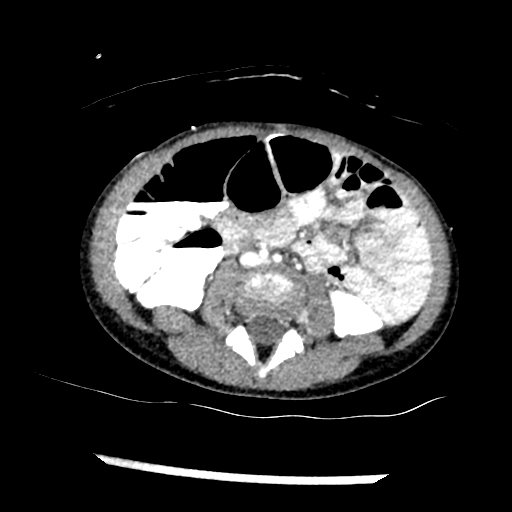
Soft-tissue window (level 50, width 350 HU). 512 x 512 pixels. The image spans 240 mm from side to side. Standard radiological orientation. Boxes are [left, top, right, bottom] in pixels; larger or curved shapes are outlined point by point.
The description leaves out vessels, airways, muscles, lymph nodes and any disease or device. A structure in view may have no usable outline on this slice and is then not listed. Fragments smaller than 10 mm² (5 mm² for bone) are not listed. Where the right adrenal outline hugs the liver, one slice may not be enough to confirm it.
Transverse CT slice, boy, 3 years old, contrast-enhanced.
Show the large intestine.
Outline 227,134 254,134 260,138 293,134 311,138 330,148 331,171 310,191 290,196 265,211 243,212 230,202 212,220 223,236 224,254 205,284 199,307 194,311 172,305 144,308 124,291 115,272 116,230 122,213 141,184 175,150 198,140; [329, 289, 383, 337].
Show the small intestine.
Outline 332,145 361,156 388,172 412,200 427,228 433,254 431,290 419,311 401,325 387,328 379,314 364,300 339,289 326,276 307,270 300,256 291,249 269,250 262,242 255,251 225,254 226,237 214,219 230,207 248,215 268,212 293,196 313,191 334,169.
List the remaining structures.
- Bones: outline 238,326 244,328 248,335 248,339 252,345 255,360 255,363 253,365 249,364 240,354 234,351 232,347 226,343 226,338 229,333; [248, 275, 262, 287]; outline 292,329 302,339 303,349 300,352 295,352 292,357 285,359 275,367 269,369 263,376 260,376 260,370 268,365 284,334; [265, 274, 291, 294]
- Skin surface: outline 220,122 270,123 339,134 395,164 424,187 450,228 457,252 459,279 455,305 447,326 420,360 393,377 342,395 301,401 263,399 211,391 168,375 131,354 102,327 86,300 79,270 82,233 94,203 116,173 139,154 193,128